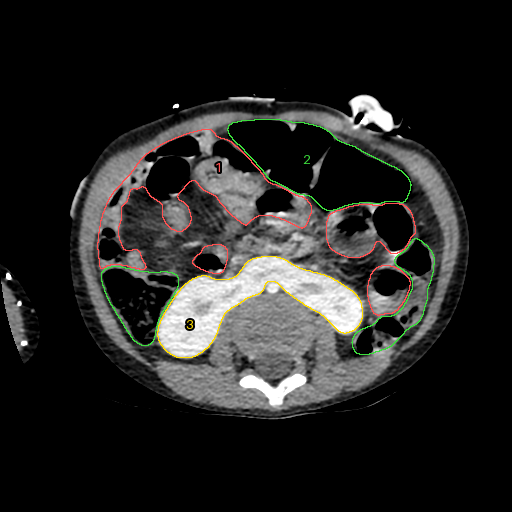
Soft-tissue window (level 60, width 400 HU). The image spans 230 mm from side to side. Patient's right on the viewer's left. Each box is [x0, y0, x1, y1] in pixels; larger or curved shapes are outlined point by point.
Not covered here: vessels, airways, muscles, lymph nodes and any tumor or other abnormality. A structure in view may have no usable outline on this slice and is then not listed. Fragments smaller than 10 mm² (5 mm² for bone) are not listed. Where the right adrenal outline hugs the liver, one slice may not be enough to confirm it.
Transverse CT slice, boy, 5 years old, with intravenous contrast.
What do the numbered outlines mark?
1: small intestine
2: large intestine
3: right and left kidneys
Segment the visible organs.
Small intestine: outline 201,129 211,129 217,136 231,141 269,182 307,199 311,213 306,225 301,228 271,215 259,215 245,225 232,216 214,195 192,180 177,196 188,206 191,220 185,229 176,231 165,223 162,205 142,186 131,189 121,207 118,235 124,249 140,252 146,267 139,269 111,264 100,268 97,249 100,220 113,191 146,153 168,140; [192, 244, 227, 273]; outline 384,203 403,204 412,214 415,233 404,249 397,253 390,253 377,241 369,253 360,257 347,257 329,247 326,239 326,221 330,213 358,204; [367, 265, 410, 315]; 37.3 cm²
Large intestine: outline 111,266 149,272 167,271 178,277 177,289 162,312 154,339 148,345 141,345 132,339 106,296 101,272; outline 254,119 304,122 326,129 338,140 401,170 411,184 407,198 403,202 360,202 333,210 322,208 310,196 270,180 229,135 227,128 232,122; outline 414,238 426,244 434,257 427,300 420,320 407,329 391,346 369,354 356,353 351,342 354,334 371,325 381,316 395,314 406,301 412,288 412,280 395,264 394,259; 35.1 cm²
Right and left kidneys: outline 261,256 283,258 300,268 329,276 352,290 361,302 359,325 352,331 340,332 276,282 268,281 260,293 246,298 224,314 214,339 202,352 192,357 176,357 163,348 157,336 158,325 185,283 201,275 215,279 231,278 248,260; 18.6 cm²
Bones: outline 296,373 304,376 305,382 285,394 282,398 281,403 276,405 270,404 269,399 266,395 257,388 245,388 239,383 244,376 253,375 264,381 272,388 276,388 286,378
Skin surface: [1, 274, 38, 349]; outline 233,97 320,104 345,116 347,124 354,130 363,127 390,138 404,134 431,151 441,162 457,190 465,213 468,257 463,286 449,321 434,343 416,362 390,381 353,399 311,413 281,418 221,415 173,401 150,390 115,365 98,346 83,320 72,284 69,258 72,203 80,183 106,146 121,134 147,122 185,108